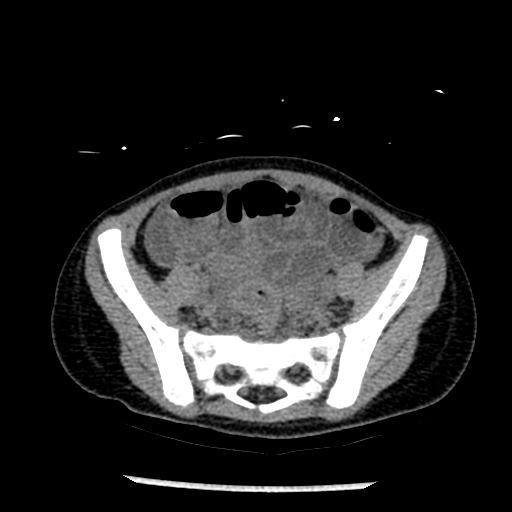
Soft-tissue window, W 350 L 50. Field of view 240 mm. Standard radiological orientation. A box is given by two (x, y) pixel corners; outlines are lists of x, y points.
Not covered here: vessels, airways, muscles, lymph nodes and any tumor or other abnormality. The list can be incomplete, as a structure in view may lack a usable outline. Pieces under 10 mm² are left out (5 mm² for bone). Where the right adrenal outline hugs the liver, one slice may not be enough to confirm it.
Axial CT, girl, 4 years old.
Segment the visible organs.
| Organ or tissue | Where |
|---|---|
| Small intestine | outline (264, 178) (347, 198) (368, 212) (383, 232) (383, 242) (370, 260) (353, 259) (326, 271) (316, 302) (299, 318) (287, 315) (278, 286) (267, 278) (252, 277) (220, 286) (203, 265) (194, 261) (159, 265) (151, 257) (144, 241) (150, 215) (167, 197) (184, 191) |
| Large intestine | (230, 281)-(281, 314) |
| Rectum | (257, 315)-(277, 336) |
| Skeleton | outline (111, 229) (116, 229) (120, 233) (122, 254) (137, 291) (162, 322) (177, 330) (178, 345) (193, 394) (193, 399) (185, 405) (171, 401) (164, 394) (150, 342) (136, 317) (108, 279) (98, 237); outline (189, 332) (206, 336) (236, 336) (251, 344) (281, 344) (289, 339) (335, 333) (339, 343) (329, 374) (318, 383) (320, 389) (312, 397) (264, 412) (260, 406) (284, 398) (287, 392) (267, 383) (239, 387) (236, 394) (252, 407) (236, 403) (219, 391) (209, 392) (207, 381) (198, 377) (194, 359) (184, 348) (184, 337) with a hole (296, 361) (305, 363) (313, 375) (310, 381) (299, 387) (281, 380) (277, 375) (281, 368) with a hole (225, 362) (241, 365) (246, 370) (234, 386) (219, 386) (211, 379) (215, 367); outline (415, 236) (422, 236) (427, 240) (415, 284) (381, 330) (355, 400) (350, 405) (335, 407) (327, 400) (338, 376) (340, 355) (346, 338) (344, 327) (357, 322) (372, 308) |
| Outer skin contour | outline (228, 156) (295, 156) (320, 162) (353, 178) (388, 202) (426, 218) (445, 235) (467, 275) (477, 316) (471, 356) (465, 370) (446, 395) (424, 409) (354, 429) (303, 439) (267, 438) (226, 435) (147, 417) (90, 393) (70, 377) (54, 348) (50, 320) (60, 271) (78, 237) (101, 212) (157, 180) (194, 164) |